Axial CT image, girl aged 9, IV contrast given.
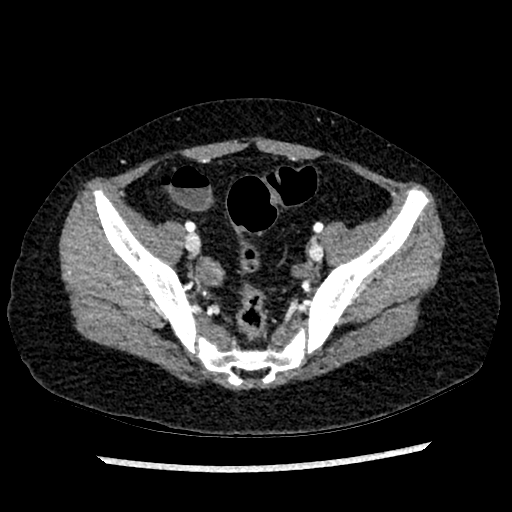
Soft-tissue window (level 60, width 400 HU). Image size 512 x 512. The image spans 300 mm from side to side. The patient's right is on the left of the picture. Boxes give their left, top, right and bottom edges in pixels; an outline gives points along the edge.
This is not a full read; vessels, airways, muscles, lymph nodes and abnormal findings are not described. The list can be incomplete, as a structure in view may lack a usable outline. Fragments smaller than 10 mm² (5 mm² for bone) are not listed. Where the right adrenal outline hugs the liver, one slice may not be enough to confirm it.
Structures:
| Structure | Location |
|---|---|
| Large intestine | outline (185, 164) (191, 165) (208, 177) (213, 193) (213, 201) (209, 207) (198, 211) (185, 209) (177, 204) (172, 197) (162, 189) (159, 181) (160, 177) (164, 174) (173, 172); outline (304, 164) (311, 164) (317, 170) (318, 187) (315, 194) (299, 205) (287, 207) (280, 204) (277, 207) (277, 217) (271, 226) (244, 235) (257, 250) (260, 265) (256, 270) (242, 275) (238, 241) (225, 207) (228, 189) (242, 175) (261, 175) (281, 165) (298, 167); outline (244, 282) (257, 288) (262, 292) (263, 302) (260, 308) (254, 306) (242, 307) (241, 290) (242, 284) |
| Rectum | outline (247, 308) (255, 308) (260, 310) (265, 318) (263, 329) (261, 333) (255, 338) (248, 336) (237, 322) (238, 314) (242, 310) |
| Gonads (ovaries) | outline (201, 257) (210, 258) (220, 266) (224, 275) (223, 282) (220, 285) (212, 287) (207, 286) (200, 281) (196, 273) (196, 264); left=290, top=263, right=311, bottom=278 |
| Skeleton | outline (96, 190) (100, 190) (108, 199) (138, 242) (175, 272) (192, 310) (196, 336) (193, 353) (178, 337) (140, 277) (108, 241) (95, 204); outline (301, 329) (303, 329) (305, 335) (305, 347) (299, 365) (277, 371) (274, 374) (274, 379) (267, 383) (263, 379) (272, 369) (269, 365) (257, 369) (245, 369) (232, 365) (229, 370) (242, 381) (240, 384) (235, 385) (228, 381) (230, 375) (228, 373) (209, 370) (198, 356) (198, 339) (200, 337) (204, 338) (214, 345) (219, 352) (223, 353) (230, 352) (234, 349) (240, 352) (272, 351) (280, 353) with a hole (229, 354) (232, 354) (236, 360) (219, 367) (211, 362) with a hole (270, 354) (280, 359) (286, 358) (289, 362) (285, 365) (266, 362) (264, 360); outline (413, 189) (421, 191) (428, 201) (407, 237) (396, 251) (361, 281) (326, 338) (309, 353) (309, 304) (318, 288) (334, 269) (359, 257) (380, 238) (402, 209) (408, 192) |
| Outer skin contour | outline (230, 98) (294, 100) (336, 112) (419, 159) (454, 191) (477, 224) (495, 270) (499, 291) (491, 337) (479, 367) (470, 378) (430, 400) (371, 423) (288, 437) (212, 437) (106, 415) (58, 397) (36, 380) (16, 343) (8, 316) (8, 301) (12, 273) (25, 233) (49, 193) (82, 158) (139, 126) (180, 108) |